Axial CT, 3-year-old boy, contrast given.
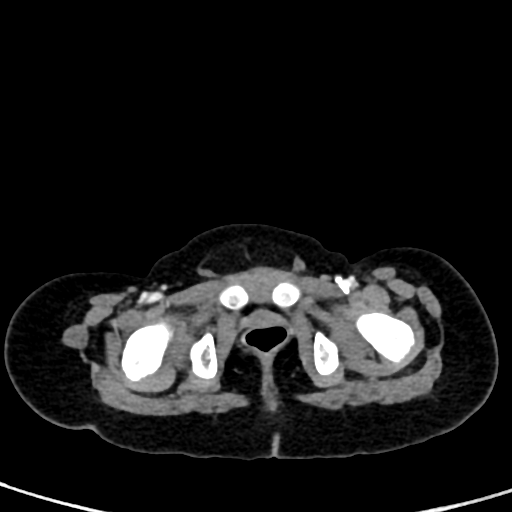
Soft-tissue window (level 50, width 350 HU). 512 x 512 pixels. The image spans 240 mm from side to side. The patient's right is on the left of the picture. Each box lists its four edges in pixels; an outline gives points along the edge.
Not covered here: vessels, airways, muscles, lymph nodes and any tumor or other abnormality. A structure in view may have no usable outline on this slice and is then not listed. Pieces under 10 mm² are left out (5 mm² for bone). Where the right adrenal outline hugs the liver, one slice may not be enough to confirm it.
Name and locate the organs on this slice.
The rectum is at left=240, top=324, right=288, bottom=356; 2.4 cm². Prostate: left=245, top=310, right=281, bottom=325. The right proximal femur is at left=122, top=322, right=173, bottom=380; 4.4 cm². Left proximal femur: left=356, top=313, right=414, bottom=361; 4.1 cm². Other bones: left=190, top=334, right=217, bottom=378; left=220, top=286, right=247, bottom=307; left=272, top=283, right=298, bottom=305; left=314, top=332, right=338, bottom=374. Skin surface at outline (229, 224) (265, 224) (292, 230) (351, 257) (393, 247) (412, 247) (447, 261) (475, 292) (495, 336) (497, 374) (484, 403) (451, 431) (396, 451) (340, 459) (236, 461) (153, 455) (123, 449) (90, 433) (55, 425) (22, 399) (1, 363) (0, 344) (12, 315) (34, 290) (55, 278) (79, 272) (140, 273) (199, 234).